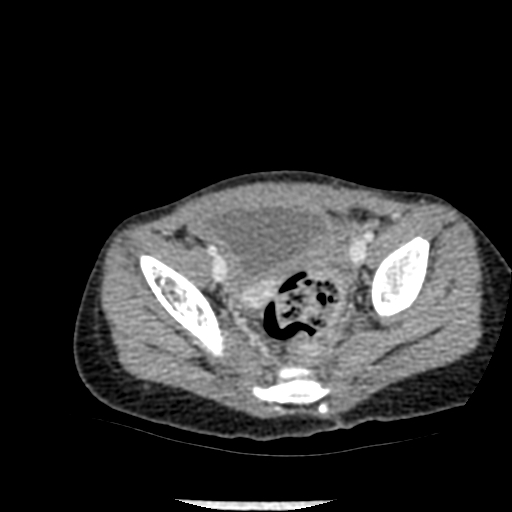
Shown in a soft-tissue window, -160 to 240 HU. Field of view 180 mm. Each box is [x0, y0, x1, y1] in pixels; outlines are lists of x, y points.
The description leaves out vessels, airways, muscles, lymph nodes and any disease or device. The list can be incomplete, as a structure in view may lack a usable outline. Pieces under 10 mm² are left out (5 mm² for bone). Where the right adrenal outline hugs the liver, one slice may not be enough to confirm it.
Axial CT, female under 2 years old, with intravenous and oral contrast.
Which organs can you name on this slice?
Urinary bladder and large intestine.
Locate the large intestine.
Outline 301,268 312,268 331,279 339,290 340,305 332,323 318,341 292,351 277,349 263,339 256,321 257,311 270,288 279,279; about 6.5 cm² on this slice.
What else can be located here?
- Urinary bladder: outline 250,203 310,206 324,217 327,233 316,243 266,272 245,283 238,283 228,269 222,247 203,218 220,208; about 8.2 cm² on this slice
- Skeleton: outline 142,256 151,256 171,268 191,283 203,296 217,322 220,337 217,352 184,327 158,300 141,268; outline 296,379 316,382 321,388 326,389 328,391 321,397 308,402 279,402 275,400 261,399 254,394 253,389 255,387 264,389 276,386 281,383 290,382; [281, 368, 306, 377]; outline 417,237 428,243 425,273 419,291 407,307 391,315 382,315 375,308 372,300 372,283 376,272 390,254
- Outer skin contour: outline 269,170 311,171 371,186 435,196 467,216 510,260 507,299 510,308 479,378 464,399 450,408 420,417 368,423 295,439 252,441 199,435 144,421 107,406 88,389 74,358 74,328 90,272 114,229 140,212 220,180